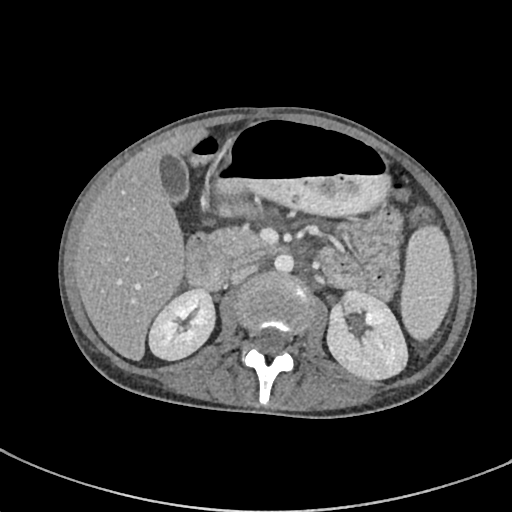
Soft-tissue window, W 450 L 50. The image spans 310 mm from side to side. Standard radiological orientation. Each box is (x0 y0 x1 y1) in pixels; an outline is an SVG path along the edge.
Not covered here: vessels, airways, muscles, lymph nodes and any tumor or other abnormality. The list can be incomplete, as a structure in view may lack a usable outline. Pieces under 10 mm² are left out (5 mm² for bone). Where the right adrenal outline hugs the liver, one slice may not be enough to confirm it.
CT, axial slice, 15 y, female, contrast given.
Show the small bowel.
At (215 200 283 223); outline M386 202L398 209L403 220V238L398 248L400 278L393 297L388 301L362 289L331 287L320 262L323 247L329 243L340 253L353 252L352 237L344 228H338V225L345 222L363 223Z.
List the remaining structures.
- Liver: outline M198 129L204 133L187 152L162 149L157 156L155 179L173 212L182 241V276L176 290L151 318L145 331L141 357L134 360L106 342L85 309L76 279L80 234L92 205L129 159L161 140Z
- Right kidney: outline M193 289H204L208 292L214 309L213 327L204 342L185 357L176 360L160 358L152 352L149 344V334L154 320L175 297Z
- Gallbladder: (157 151 188 199)
- Duodenum: (184 230 227 291); outline M277 245H283L288 249L284 253L269 254L238 267H230V261L234 258Z
- Large bowel: (189 132 220 166); outline M400 187H409L413 189L433 210L435 213L436 220L426 221L415 227H410L408 224L407 213L392 199V191Z; outline M453 305V312L438 341L427 354L423 358H421L414 350L412 344L424 343L429 341L440 330Z
- Pancreas: (211 227 267 258)
- Stomach: outline M269 118L309 122L352 134L370 143L382 154L388 166V197L369 211L339 218L304 213L253 194L232 200L218 197L213 179L228 156L235 136L248 124Z
- Vertebral canal: (261 334 281 354)
- Left kidney: outline M352 290L375 296L397 321L407 351V363L395 375L379 380L364 379L342 366L331 353L326 340L330 312Z
- Spleen: outline M429 224L438 227L446 238L453 265V288L438 327L427 338L418 340L409 334L404 325L401 296L409 239L417 229Z
- Bone: outline M252 349H254L263 356L264 363L267 366H270L277 356L285 353H287L293 361V365L290 370H282L276 375L270 388L269 398L264 404L261 403L259 400L260 384L256 370L253 367L246 365L243 359Z; (261 321 288 331); (296 288 304 297)
- Body surface (skin): outline M238 107L306 108L345 118L412 157L452 200L473 248L477 276L475 306L457 357L447 371L419 396L381 411L329 419L191 407L140 395L116 385L90 363L77 345L62 307L58 255L66 220L83 189L116 155L155 130L201 112Z